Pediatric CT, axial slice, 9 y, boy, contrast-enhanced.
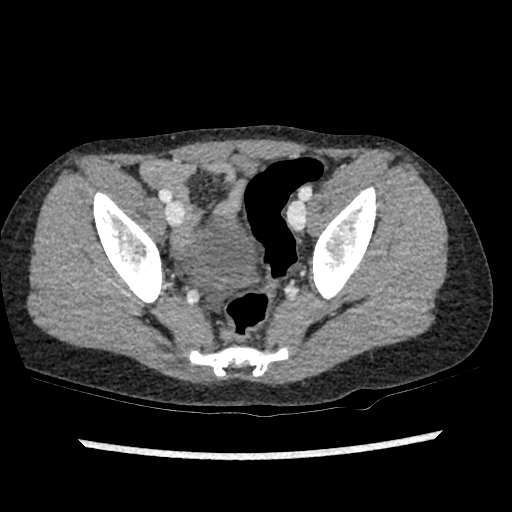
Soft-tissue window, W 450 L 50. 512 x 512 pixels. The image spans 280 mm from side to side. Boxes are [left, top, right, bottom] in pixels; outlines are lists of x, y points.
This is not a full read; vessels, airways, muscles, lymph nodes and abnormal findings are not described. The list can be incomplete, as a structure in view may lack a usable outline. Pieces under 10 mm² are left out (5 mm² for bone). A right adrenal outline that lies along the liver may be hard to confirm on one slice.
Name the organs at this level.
Small intestine, large intestine and urinary bladder.
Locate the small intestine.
Outline 233,153 247,154 262,162 242,186 238,216 215,216 212,213 215,204 228,195 226,174 197,170 188,182 189,195 191,201 204,209 205,213 187,245 184,256 179,260 172,259 169,252 169,232 183,222 186,216 184,204 169,188 154,189 144,183 138,172 139,164 143,160 155,157 197,164 218,160.
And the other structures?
- Large intestine: outline 303,154 320,156 328,169 320,180 298,188 285,209 285,219 298,246 299,266 278,286 269,315 258,330 242,344 222,342 220,331 226,323 226,302 234,295 264,283 260,254 242,214 246,183 267,164
- Urinary bladder: outline 215,218 235,220 249,235 258,259 258,275 251,285 232,290 217,290 201,286 189,278 185,257 190,244 201,227
- Bones: outline 98,192 105,194 138,225 157,248 162,286 152,302 145,302 139,298 108,259 93,214 94,196; outline 233,347 250,348 263,354 275,353 282,348 286,348 288,356 286,359 271,361 267,365 266,370 258,376 253,374 256,366 250,364 247,360 244,360 239,364 237,364 234,360 230,361 222,368 225,374 223,376 218,376 214,373 212,366 193,363 189,358 189,355 192,351 197,351 202,355 207,355 216,354; outline 370,187 375,192 376,209 366,250 357,268 341,289 332,297 325,298 318,291 313,279 312,262 315,245 329,223 360,192
- Skin surface: outline 242,126 287,126 328,134 386,138 416,153 449,183 473,222 492,284 492,309 487,329 464,360 446,371 413,383 390,389 359,391 336,401 303,407 190,407 156,403 54,379 27,365 18,349 1,299 0,271 1,223 25,188 57,158 90,142